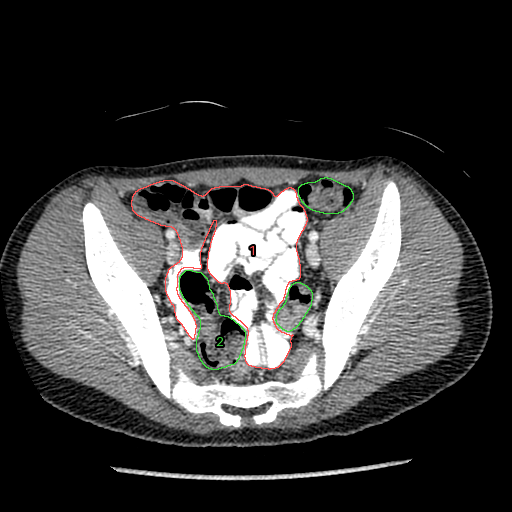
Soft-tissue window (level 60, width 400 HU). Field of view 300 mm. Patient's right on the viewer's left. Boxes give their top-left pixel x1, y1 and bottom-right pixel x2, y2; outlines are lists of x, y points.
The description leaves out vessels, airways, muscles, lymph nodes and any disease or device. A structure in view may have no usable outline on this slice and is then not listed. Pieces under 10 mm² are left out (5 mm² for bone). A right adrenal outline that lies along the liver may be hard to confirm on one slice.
CT, axial slice, boy, 14 years old.
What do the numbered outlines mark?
1: small intestine
2: large intestine
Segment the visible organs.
- Small intestine: outline [163, 180, 173, 180, 202, 196, 214, 187, 243, 184, 268, 189, 275, 196, 288, 187, 295, 190, 307, 221, 296, 243, 300, 277, 288, 283, 283, 300, 272, 318, 279, 330, 293, 335, 291, 347, 278, 367, 255, 367, 245, 361, 247, 328, 229, 311, 227, 284, 218, 282, 207, 269, 215, 220, 201, 248, 201, 268, 184, 267, 177, 275, 177, 293, 195, 320, 193, 339, 176, 319, 174, 307, 165, 291, 165, 277, 168, 269, 182, 256, 180, 240, 172, 227, 137, 215, 131, 206, 135, 191]; 59.8 cm²
- Large intestine: outline [185, 270, 201, 272, 208, 280, 219, 313, 230, 317, 244, 329, 243, 348, 234, 364, 211, 369, 200, 360, 196, 351, 200, 320, 179, 290, 179, 277]; x1=275 y1=282 x2=312 y2=331; x1=298 y1=177 x2=353 y2=213; 21.5 cm²
- Bones: outline [88, 203, 100, 211, 120, 253, 146, 284, 152, 297, 169, 358, 170, 394, 179, 381, 179, 370, 197, 386, 217, 383, 247, 387, 267, 382, 293, 383, 300, 378, 313, 355, 321, 384, 319, 391, 305, 405, 285, 407, 272, 421, 259, 424, 254, 416, 264, 414, 273, 404, 271, 400, 252, 407, 222, 403, 220, 408, 224, 412, 240, 417, 240, 424, 236, 427, 223, 424, 213, 412, 191, 412, 173, 397, 165, 396, 144, 367, 136, 344, 92, 281, 81, 221]; outline [390, 182, 397, 188, 400, 200, 401, 241, 396, 262, 399, 265, 393, 268, 383, 289, 373, 300, 341, 371, 325, 389, 325, 351, 322, 342, 325, 313, 337, 283, 359, 257, 371, 235, 383, 192]
- Skin surface: outline [243, 154, 280, 154, 327, 160, 388, 156, 406, 163, 436, 188, 471, 231, 489, 277, 491, 328, 474, 365, 458, 381, 430, 400, 385, 423, 352, 435, 275, 447, 187, 448, 161, 445, 95, 427, 51, 405, 37, 388, 22, 359, 1, 298, 1, 247, 21, 217, 51, 188, 85, 168, 151, 166, 190, 158]